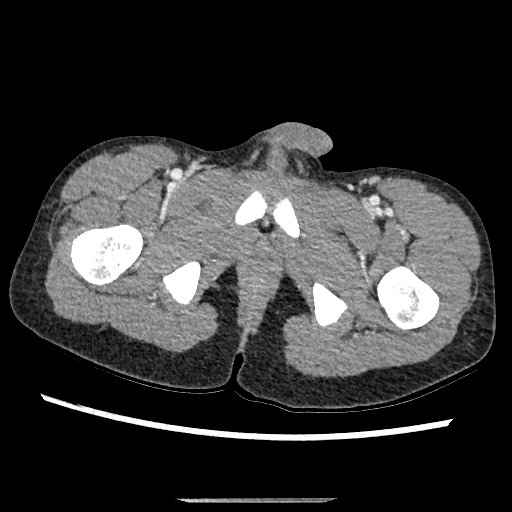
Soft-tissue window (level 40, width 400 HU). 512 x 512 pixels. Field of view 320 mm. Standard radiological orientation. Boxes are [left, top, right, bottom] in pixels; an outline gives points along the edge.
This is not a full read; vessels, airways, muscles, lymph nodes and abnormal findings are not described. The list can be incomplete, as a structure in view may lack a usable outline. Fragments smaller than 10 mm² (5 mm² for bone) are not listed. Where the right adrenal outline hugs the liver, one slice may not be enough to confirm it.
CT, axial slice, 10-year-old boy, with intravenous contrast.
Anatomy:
- Rectum: [244, 258, 272, 285]
- Right proximal femur: outline 119,225 132,226 140,233 142,238 140,253 114,280 105,284 90,283 72,263 72,241 88,230
- Left proximal femur: outline 399,266 408,268 428,285 439,299 438,308 434,316 418,327 403,329 395,324 389,318 378,298 378,283 388,271
- Other bones: [163, 261, 200, 304]; [235, 191, 267, 224]; [273, 198, 299, 237]; [313, 283, 346, 326]
- Skin surface: outline 290,122 312,126 326,135 329,147 318,157 325,171 346,172 379,167 412,170 447,183 472,206 487,235 495,292 493,338 486,353 473,366 422,391 388,403 347,409 288,407 256,397 239,386 237,376 243,363 239,353 232,361 230,377 223,385 210,389 166,387 83,359 42,339 17,317 9,293 14,266 50,186 81,153 106,140 125,136 159,136 218,150